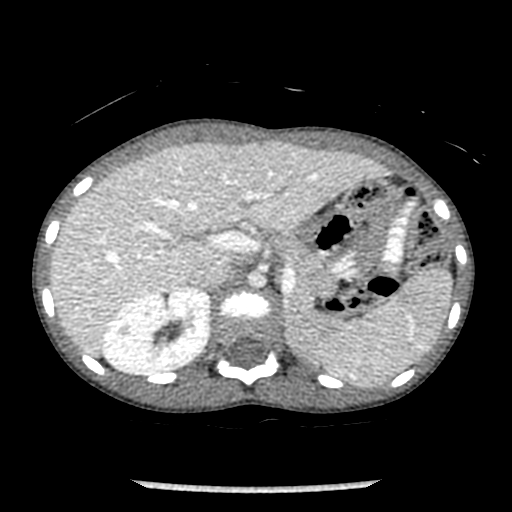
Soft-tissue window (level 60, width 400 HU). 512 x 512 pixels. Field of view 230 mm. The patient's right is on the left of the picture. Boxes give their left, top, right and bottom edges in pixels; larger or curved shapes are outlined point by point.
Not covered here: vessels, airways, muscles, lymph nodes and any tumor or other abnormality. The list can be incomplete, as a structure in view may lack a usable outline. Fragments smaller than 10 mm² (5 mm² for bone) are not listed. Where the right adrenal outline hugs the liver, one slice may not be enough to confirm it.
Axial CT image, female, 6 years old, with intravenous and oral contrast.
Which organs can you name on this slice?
Liver, right kidney, spinal canal, stomach, large intestine, spleen and small intestine.
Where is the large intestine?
Outline (429, 200) (437, 212) (454, 258) (454, 265) (450, 270) (432, 266) (407, 279) (378, 304) (356, 313) (321, 313) (313, 308) (314, 302) (334, 291) (338, 279) (342, 278) (348, 283) (359, 282) (381, 264) (401, 263) (412, 213); left=338, top=175, right=396, bottom=224.
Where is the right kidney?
Outline (182, 287) (201, 290) (210, 299) (210, 336) (190, 363) (146, 375) (118, 368) (104, 358) (104, 340) (125, 305) (147, 295) (160, 295) (168, 301) (170, 295).
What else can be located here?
Liver: outline (262, 140) (351, 154) (395, 173) (367, 179) (345, 189) (289, 230) (258, 229) (263, 239) (259, 249) (207, 293) (202, 293) (194, 285) (185, 285) (131, 299) (107, 324) (101, 357) (92, 357) (72, 343) (60, 329) (54, 315) (50, 270) (62, 227) (80, 199) (115, 170) (167, 148) (198, 142) (245, 145)
Spinal canal: left=233, top=337, right=261, bottom=368
Stomach: left=311, top=212, right=359, bottom=256
Spleen: outline (429, 269) (445, 270) (452, 283) (443, 324) (420, 358) (373, 387) (352, 386) (321, 366) (317, 349) (332, 326) (365, 318) (404, 284)
Small intestine: outline (393, 206) (398, 207) (403, 213) (396, 230) (401, 242) (400, 255) (390, 265) (357, 277) (339, 279) (330, 274) (324, 267) (325, 260) (349, 245) (363, 225) (387, 222)
Bones: left=42, top=289, right=53, bottom=316; left=45, top=221, right=59, bottom=243; left=74, top=177, right=92, bottom=195; left=82, top=355, right=103, bottom=374; left=148, top=371, right=175, bottom=383; outline (270, 355) (274, 357) (278, 365) (276, 370) (271, 375) (258, 377) (249, 384) (247, 384) (237, 377) (226, 377) (222, 375) (219, 372) (219, 368) (217, 366) (221, 361) (225, 361) (230, 366) (240, 367) (245, 370) (249, 370) (253, 367) (264, 364); left=222, top=292, right=268, bottom=316; left=318, top=375, right=342, bottom=388; left=392, top=370, right=413, bottom=386; left=435, top=200, right=449, bottom=219; left=448, top=306, right=459, bottom=327; left=455, top=245, right=466, bottom=263
Skin surface: outline (194, 118) (236, 120) (274, 128) (325, 126) (368, 134) (405, 153) (442, 188) (457, 209) (469, 237) (474, 264) (473, 292) (455, 341) (421, 384) (390, 403) (348, 413) (305, 414) (244, 406) (205, 413) (169, 414) (115, 399) (89, 384) (67, 365) (41, 323) (32, 292) (34, 249) (46, 213) (63, 188) (104, 153) (152, 128)